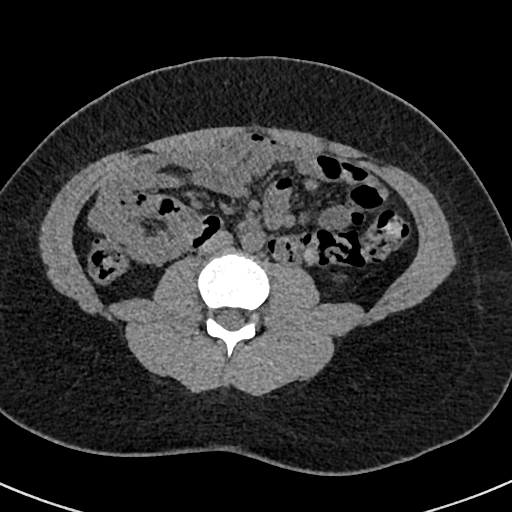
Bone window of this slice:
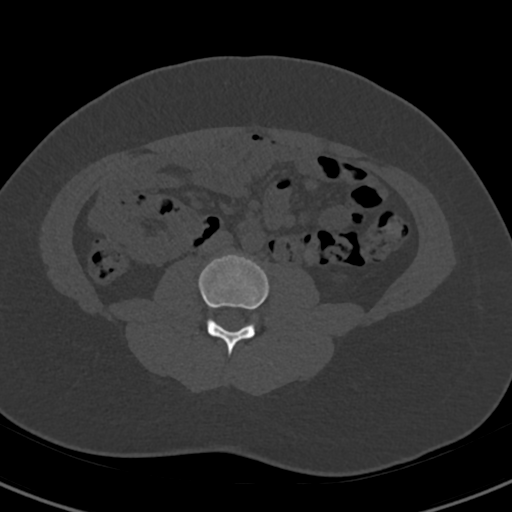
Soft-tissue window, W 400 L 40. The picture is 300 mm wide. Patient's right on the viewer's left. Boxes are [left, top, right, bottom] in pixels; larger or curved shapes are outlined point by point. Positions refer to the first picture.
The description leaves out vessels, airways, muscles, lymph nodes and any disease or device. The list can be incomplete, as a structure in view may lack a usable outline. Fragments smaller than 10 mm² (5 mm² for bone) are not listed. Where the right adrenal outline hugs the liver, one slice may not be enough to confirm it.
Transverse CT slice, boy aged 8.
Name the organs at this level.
Small bowel, large bowel and left kidney.
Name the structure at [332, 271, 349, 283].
Left kidney.
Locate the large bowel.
At [86, 237, 129, 284]; outline 383,209 395,211 412,227 405,244 391,253 383,263 362,269 341,265 284,265 273,259 266,249 270,238 297,234 317,227 333,232 357,229 363,233 374,215.
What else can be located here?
- Small bowel: outline 248,131 353,162 382,183 388,199 366,217 362,226 329,229 318,222 319,215 330,204 345,203 346,184 326,182 309,191 304,187 296,166 291,161 282,161 273,164 261,177 251,179 243,197 196,185 148,191 175,196 201,215 219,215 233,236 233,240 224,246 210,239 196,251 170,261 143,263 130,257 101,231 89,227 88,215 98,191 115,174 154,156 203,150; outline 283,176 291,178 293,182 290,199 291,212 294,215 298,215 303,211 307,211 311,216 311,222 292,227 280,226 275,229 257,229 237,234 235,225 244,217 246,204 251,200 261,201 268,186 274,180
- Bone: outline 228,254 251,260 266,275 269,286 268,292 265,299 257,307 247,309 224,305 212,308 204,301 198,286 201,272 212,260; outline 209,319 213,320 228,331 237,331 244,326 252,323 254,325 255,332 253,336 250,338 245,338 237,341 232,348 231,353 228,354 226,343 220,337 212,336 208,333 207,321
- Body surface (skin): outline 217,56 298,58 336,66 366,78 410,103 432,120 454,143 480,179 510,230 511,381 510,388 491,413 465,436 409,461 377,471 324,476 292,471 219,451 150,457 87,453 48,441 1,416 1,184 60,123 115,86 151,70